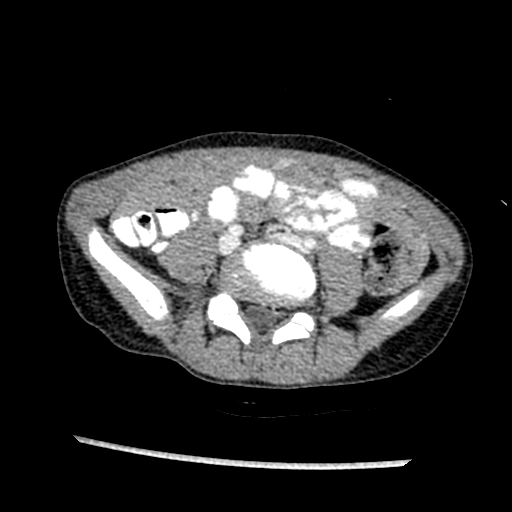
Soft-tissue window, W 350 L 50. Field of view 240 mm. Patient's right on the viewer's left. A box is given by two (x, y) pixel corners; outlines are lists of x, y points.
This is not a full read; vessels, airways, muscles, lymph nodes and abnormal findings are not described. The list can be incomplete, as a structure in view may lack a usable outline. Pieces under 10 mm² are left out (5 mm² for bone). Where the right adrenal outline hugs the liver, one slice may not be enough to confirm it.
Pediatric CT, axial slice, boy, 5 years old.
Structures:
The large intestine is at outline (197, 163) (217, 164) (224, 171) (221, 178) (205, 190) (203, 204) (206, 217) (202, 221) (174, 235) (157, 251) (129, 246) (113, 235) (110, 230) (112, 213) (135, 184) (165, 170); outline (387, 217) (402, 218) (418, 226) (427, 238) (429, 250) (417, 281) (393, 293) (382, 295) (368, 289) (364, 282) (363, 271) (371, 246) (374, 224). The small intestine is at outline (248, 163) (300, 186) (340, 178) (372, 182) (389, 194) (397, 214) (379, 218) (373, 223) (369, 245) (361, 255) (341, 251) (317, 237) (293, 230) (266, 212) (242, 204) (237, 206) (237, 215) (230, 220) (212, 218) (206, 206) (207, 192). Skeleton: outline (94, 229) (121, 260) (158, 289) (167, 310) (162, 317) (156, 319) (149, 314) (136, 297) (91, 254) (89, 248) (89, 235); outline (222, 293) (227, 294) (235, 302) (238, 310) (237, 313) (249, 332) (250, 336) (249, 341) (247, 343) (245, 343) (231, 330) (215, 324) (209, 318) (208, 309) (210, 300); outline (257, 245) (280, 245) (303, 258) (314, 275) (315, 287) (313, 291) (308, 296) (299, 299) (297, 297) (281, 297) (275, 292) (265, 290) (260, 281) (254, 277) (244, 264) (243, 254); outline (299, 312) (307, 314) (312, 319) (313, 328) (307, 331) (309, 335) (307, 337) (287, 339) (275, 344) (272, 340) (275, 331) (288, 323) (294, 315); (383, 290)-(420, 317). Outer skin contour: outline (221, 131) (307, 134) (335, 140) (402, 174) (455, 214) (469, 238) (471, 275) (455, 320) (428, 356) (399, 374) (374, 381) (297, 389) (242, 388) (212, 383) (166, 359) (122, 349) (82, 318) (68, 296) (58, 255) (57, 215) (67, 189) (80, 177) (100, 168) (187, 138).